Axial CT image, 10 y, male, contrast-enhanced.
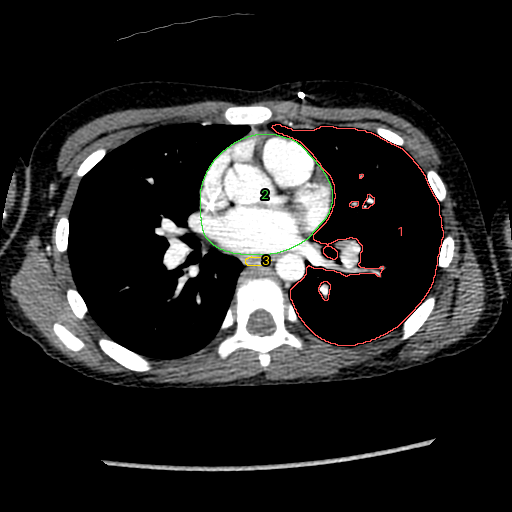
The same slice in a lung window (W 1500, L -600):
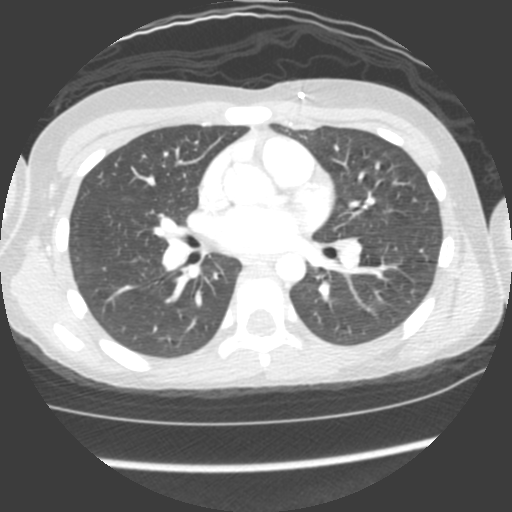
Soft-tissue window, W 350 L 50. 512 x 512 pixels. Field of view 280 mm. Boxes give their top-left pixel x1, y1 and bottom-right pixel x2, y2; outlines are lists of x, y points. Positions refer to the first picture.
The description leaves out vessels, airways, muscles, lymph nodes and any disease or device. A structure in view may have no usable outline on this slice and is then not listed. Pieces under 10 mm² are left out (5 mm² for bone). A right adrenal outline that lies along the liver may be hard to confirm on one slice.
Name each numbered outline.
1: left lung
2: heart
3: esophagus
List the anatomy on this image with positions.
Right lung: outline [181, 124, 245, 126, 248, 130, 220, 151, 207, 166, 197, 188, 197, 207, 182, 224, 159, 214, 159, 224, 153, 232, 167, 242, 161, 262, 168, 271, 179, 268, 182, 272, 176, 278, 173, 294, 166, 300, 175, 300, 186, 282, 200, 273, 200, 260, 186, 263, 196, 250, 202, 258, 211, 253, 236, 258, 241, 270, 215, 334, 191, 353, 156, 357, 122, 345, 91, 314, 78, 290, 70, 263, 70, 213, 82, 179, 109, 153, 141, 134]; x1=185 y1=236 x2=199 y2=247. Heart at outline [255, 134, 276, 134, 300, 144, 325, 173, 332, 189, 332, 203, 326, 218, 301, 243, 277, 253, 232, 253, 216, 247, 205, 237, 200, 220, 200, 189, 213, 160, 234, 142]. Esophagus at x1=245 y1=256 x2=271 y2=265. Vertebral canal at x1=247 y1=310 x2=274 y2=335. The left lung is at outline [275, 124, 293, 130, 333, 126, 371, 132, 402, 148, 425, 175, 439, 204, 443, 230, 435, 275, 421, 302, 387, 333, 355, 345, 337, 345, 315, 335, 298, 316, 290, 299, 290, 289, 304, 276, 308, 265, 346, 276, 359, 273, 379, 276, 383, 267, 360, 267, 362, 246, 351, 237, 328, 244, 337, 251, 335, 259, 323, 253, 327, 245, 314, 240, 313, 234, 332, 210, 334, 185, 313, 155, 299, 141, 276, 132, 271, 127] with a hole [368, 194, 374, 198, 374, 202, 367, 208, 363, 208] with a hole [324, 281, 330, 285, 326, 300, 318, 290]. The bone is at outline [55, 324, 64, 327, 83, 345, 76, 350, 69, 348, 54, 331]; x1=55 y1=219 x2=68 y2=250; x1=67 y1=291 x2=86 y2=317; x1=78 y1=150 x2=104 y2=175; outline [103, 340, 113, 342, 132, 352, 145, 363, 146, 368, 143, 370, 135, 370, 122, 365, 102, 349, 100, 343]; outline [259, 280, 270, 281, 279, 289, 284, 306, 283, 328, 300, 344, 296, 347, 288, 343, 282, 343, 268, 350, 266, 353, 269, 356, 269, 361, 265, 366, 262, 365, 259, 358, 261, 352, 257, 350, 238, 347, 225, 356, 222, 356, 219, 351, 221, 345, 231, 338, 238, 329, 237, 294, 239, 289, 250, 282] with a hole [259, 308, 268, 311, 276, 323, 276, 331, 272, 336, 254, 336, 245, 329, 249, 314]; x1=223 y1=311 x2=233 y2=326; x1=225 y1=106 x2=271 y2=123; x1=288 y1=306 x2=295 y2=320; x1=378 y1=129 x2=402 y2=144; outline [429, 299, 433, 300, 433, 306, 428, 316, 416, 331, 411, 335, 405, 337, 406, 321, 421, 305]; x1=428 y1=172 x2=445 y2=199; x1=439 y1=238 x2=454 y2=266. Body surface (skin): outline [303, 80, 364, 82, 409, 97, 429, 112, 453, 139, 483, 207, 510, 216, 510, 296, 496, 324, 482, 340, 448, 357, 363, 379, 271, 386, 140, 388, 115, 385, 83, 375, 49, 356, 13, 325, 1, 298, 1, 210, 16, 170, 42, 133, 59, 116, 98, 92, 132, 82, 175, 81, 256, 90].